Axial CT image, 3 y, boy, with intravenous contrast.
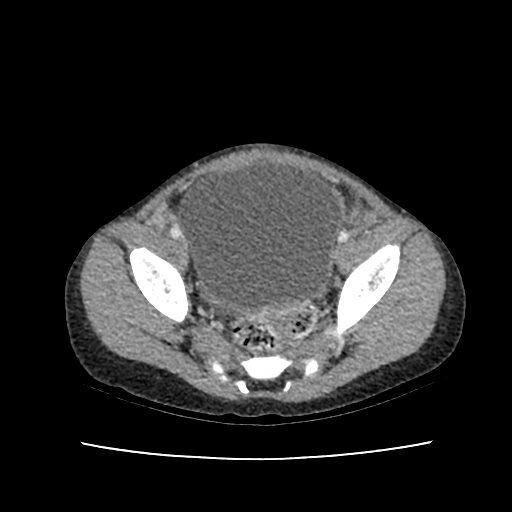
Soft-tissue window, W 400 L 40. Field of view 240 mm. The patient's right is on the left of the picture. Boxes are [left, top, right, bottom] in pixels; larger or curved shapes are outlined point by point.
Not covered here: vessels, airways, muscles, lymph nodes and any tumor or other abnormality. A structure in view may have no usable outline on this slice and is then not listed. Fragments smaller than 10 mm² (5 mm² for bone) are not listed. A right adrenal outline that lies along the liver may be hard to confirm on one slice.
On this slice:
| Label | Position |
|---|---|
| Small intestine | [347, 195, 362, 223] |
| Large intestine | outline 305,300 311,300 315,305 318,313 317,321 311,331 301,340 293,343 286,343 271,327 267,318 267,313 271,310 291,306 |
| Urinary bladder | outline 264,160 303,166 314,172 338,197 342,219 335,240 329,282 322,294 287,305 252,311 225,309 211,302 202,290 178,220 178,210 186,192 203,176 |
| Rectum | outline 260,313 265,314 265,320 269,328 281,342 282,348 280,350 272,353 255,353 238,347 229,339 227,328 233,318 239,315 |
| Bones | outline 142,247 170,264 182,279 188,302 186,314 182,320 177,321 163,314 148,301 139,288 132,271 130,254 134,249; [213, 363, 222, 372]; [221, 375, 227, 381]; [237, 381, 248, 393]; outline 273,356 277,356 290,362 277,375 273,377 254,377 246,370 242,364 242,362 255,357; [284, 382, 290, 391]; [306, 360, 317, 374]; outline 388,244 395,245 399,249 398,267 394,278 378,301 338,336 336,332 338,326 337,308 346,280 360,264 |
| Skin surface | outline 250,143 300,148 339,164 401,206 441,240 457,266 465,299 461,333 443,362 416,379 364,401 293,417 195,413 137,397 101,383 86,372 72,348 65,314 68,273 83,245 100,227 183,167 213,152 |